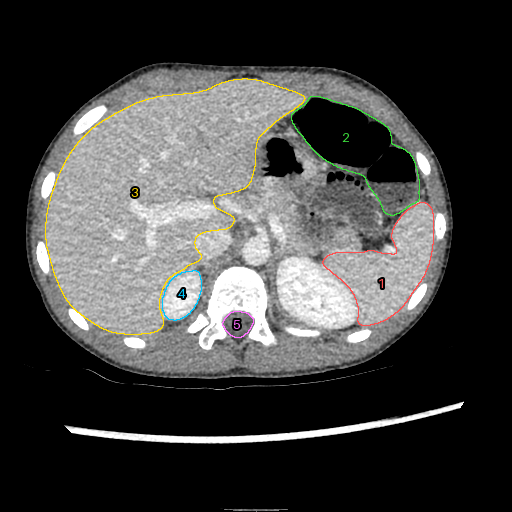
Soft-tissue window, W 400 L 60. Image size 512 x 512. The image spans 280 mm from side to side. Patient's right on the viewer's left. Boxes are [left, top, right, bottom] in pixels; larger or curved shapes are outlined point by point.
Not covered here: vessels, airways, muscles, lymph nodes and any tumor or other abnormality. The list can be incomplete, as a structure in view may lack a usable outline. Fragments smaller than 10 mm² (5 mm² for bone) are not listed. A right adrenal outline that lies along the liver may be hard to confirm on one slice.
Axial CT, 10-year-old male, IV contrast given.
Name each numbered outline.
1: spleen
2: large intestine
3: liver
4: right kidney
5: spinal canal
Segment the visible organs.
Spinal canal: [222, 311, 253, 337]
Liver: outline 242,78 261,80 295,91 305,98 258,138 249,184 214,198 215,206 233,216 234,221 226,229 206,231 195,238 195,247 201,258 171,276 162,289 159,299 162,327 141,334 116,333 99,327 77,312 64,297 46,247 48,203 66,158 92,127 136,102 162,95 198,92 221,82
Spleen: outline 419,202 427,203 433,213 433,244 425,274 397,312 378,323 361,325 357,321 358,307 354,295 322,261 335,252 374,250 395,253 392,229 400,216
Stomach: outline 271,132 287,136 302,144 314,158 317,164 317,172 303,185 282,189 270,197 263,197 253,192 251,185 257,168 258,142 263,136
Pancreas: outline 244,191 251,192 264,199 272,198 278,192 288,191 293,197 303,229 313,242 325,243 335,235 339,228 349,228 356,233 360,246 325,249 317,255 287,253 285,251 286,235 275,210 273,209 267,214 261,205 239,206 233,202 234,196
Small intestine: outline 332,168 360,176 377,201 382,216 382,233 377,239 370,240 349,226 338,226 332,237 325,241 315,241 306,231 294,193 309,186 318,174
Large intestine: outline 310,96 355,107 387,126 391,142 409,152 415,162 419,179 418,201 399,213 387,214 362,175 337,167 319,156 291,120 291,114
Right adrenal gland: [201, 263, 211, 274]
Right kidney: [162, 270, 201, 320]
Left kidney: outline 288,257 305,257 321,265 350,292 356,308 356,318 352,324 340,328 310,327 284,309 278,299 276,274 278,265
Skeleton: [36, 242, 49, 273]; [41, 172, 55, 198]; [68, 309, 88, 330]; outline 98,106 103,106 106,109 102,116 86,130 80,134 75,134 74,128 79,119 84,114; [124, 337, 145, 348]; outline 231,267 252,270 262,279 267,296 264,316 274,343 265,345 248,336 255,320 249,312 244,310 233,309 222,317 221,323 226,335 222,339 215,339 209,349 204,349 199,344 202,328 193,333 187,330 199,314 203,315 208,322 210,321 207,309 214,282 224,270; [286, 327, 319, 336]; [347, 329, 370, 342]; [407, 283, 426, 309]; [416, 152, 430, 174]; [434, 213, 446, 238]
Outer skin contour: outline 166,62 222,66 317,66 342,70 383,92 424,138 437,158 447,186 451,207 449,254 431,303 413,326 389,347 360,365 303,377 164,379 125,371 102,361 56,324 36,287 26,252 27,202 36,169 55,135 83,104 125,75 145,66